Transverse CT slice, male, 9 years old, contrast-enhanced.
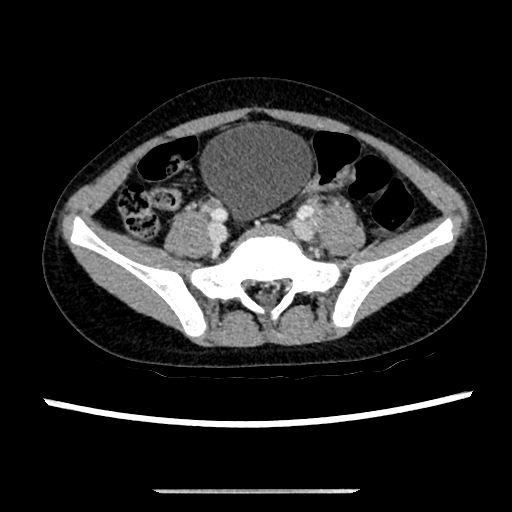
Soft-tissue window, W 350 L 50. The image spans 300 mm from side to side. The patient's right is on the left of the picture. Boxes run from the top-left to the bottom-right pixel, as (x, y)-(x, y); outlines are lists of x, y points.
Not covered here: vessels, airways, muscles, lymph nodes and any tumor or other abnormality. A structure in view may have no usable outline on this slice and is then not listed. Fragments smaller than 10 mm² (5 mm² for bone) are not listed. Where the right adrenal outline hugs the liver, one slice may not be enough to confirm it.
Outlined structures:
Large intestine: outline (129, 182) (140, 183) (148, 192) (155, 187) (170, 187) (181, 192) (181, 204) (175, 211) (164, 211) (153, 205) (151, 207) (161, 222) (157, 235) (151, 241) (141, 241) (129, 234) (116, 209) (115, 200) (118, 191); (135, 134)-(199, 181); outline (318, 129) (347, 132) (361, 142) (362, 156) (372, 152) (390, 162) (393, 175) (405, 183) (416, 204) (404, 225) (394, 231) (386, 231) (372, 221) (370, 207) (384, 187) (360, 200) (350, 199) (345, 185) (318, 192) (301, 192) (314, 174) (316, 159) (311, 139). Urinary bladder: outline (249, 124) (278, 126) (300, 136) (309, 147) (312, 166) (305, 184) (297, 193) (274, 208) (239, 223) (227, 205) (204, 183) (200, 159) (206, 145) (217, 135). Skeleton: outline (77, 217) (106, 245) (124, 257) (148, 267) (175, 272) (182, 279) (201, 311) (205, 323) (203, 332) (197, 336) (188, 334) (168, 303) (145, 282) (108, 257) (73, 243) (71, 236) (74, 220); outline (267, 236) (292, 242) (304, 256) (314, 262) (334, 264) (339, 275) (333, 285) (323, 291) (297, 291) (274, 318) (272, 310) (291, 289) (291, 278) (247, 278) (240, 282) (245, 294) (263, 312) (249, 308) (238, 296) (211, 298) (192, 282) (191, 275) (195, 270) (222, 264) (248, 239); outline (447, 219) (452, 224) (452, 238) (450, 241) (414, 256) (384, 276) (362, 300) (351, 324) (348, 326) (336, 325) (333, 320) (336, 302) (354, 266) (390, 256) (409, 247). The outer skin contour is at outline (244, 76) (295, 80) (337, 94) (424, 147) (460, 180) (483, 225) (486, 260) (474, 293) (440, 329) (409, 347) (358, 362) (183, 369) (115, 357) (88, 341) (62, 314) (46, 285) (42, 250) (50, 217) (69, 182) (103, 149) (165, 101) (208, 82).